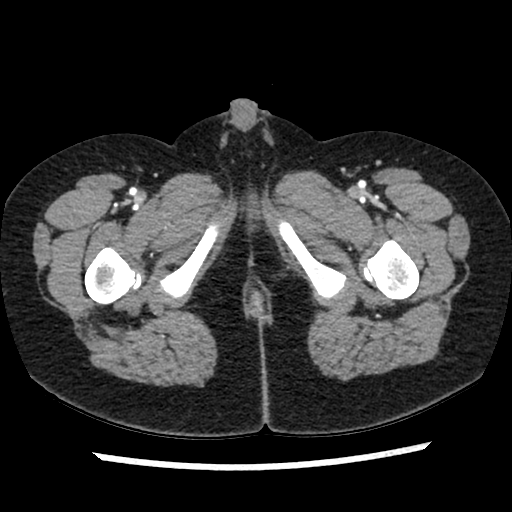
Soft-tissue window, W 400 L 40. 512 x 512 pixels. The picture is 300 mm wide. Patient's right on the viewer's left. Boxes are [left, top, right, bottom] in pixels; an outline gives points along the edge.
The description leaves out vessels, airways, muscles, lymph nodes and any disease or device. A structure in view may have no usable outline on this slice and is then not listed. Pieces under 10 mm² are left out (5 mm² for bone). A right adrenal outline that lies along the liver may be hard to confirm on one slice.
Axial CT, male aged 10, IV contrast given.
On this slice:
[{"structure": "right proximal femur", "location": ["[84, 248, 141, 303]"]},
{"structure": "left proximal femur", "location": ["[363, 240, 418, 299]"]},
{"structure": "other bones", "location": ["outline 210,226 215,226 215,230 217,233 211,247 208,250 186,292 177,297 173,296 162,287 160,281 184,264", "outline 282,222 286,222 291,226 295,234 315,260 345,276 343,286 335,294 330,297 325,297 318,293 306,271 282,237 280,233 280,224"]},
{"structure": "outer skin contour", "location": ["outline 237,100 249,100 319,138 374,130 409,136 453,154 488,183 510,217 510,297 493,349 471,386 416,415 357,433 291,437 264,431 227,439 180,439 132,431 90,417 58,400 34,379 22,358 1,298 1,213 13,189 39,163 84,140 117,133 169,140"]}]